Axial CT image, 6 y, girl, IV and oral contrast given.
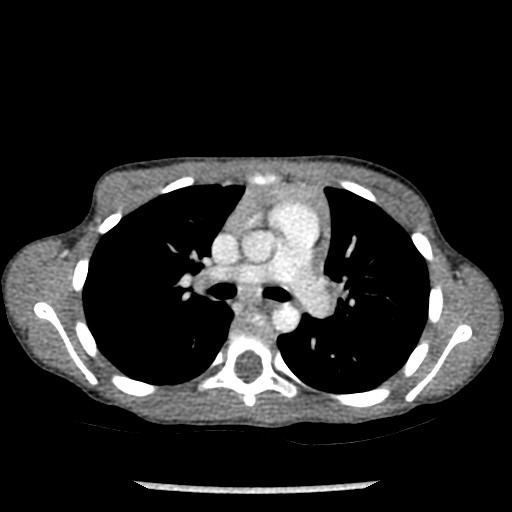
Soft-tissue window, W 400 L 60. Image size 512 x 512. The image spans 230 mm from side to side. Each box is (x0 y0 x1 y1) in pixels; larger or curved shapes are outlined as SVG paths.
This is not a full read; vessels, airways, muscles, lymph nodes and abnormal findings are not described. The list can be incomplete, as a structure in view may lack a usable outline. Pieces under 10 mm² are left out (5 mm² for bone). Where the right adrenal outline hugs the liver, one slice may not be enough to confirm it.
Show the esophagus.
At (238 287 260 305).
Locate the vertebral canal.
Outline M248 350L256 352L261 357L263 363V369L258 377L249 381L241 379L234 370V364L238 357Z.
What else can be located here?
Right lung: outline M191 186H239L243 192L211 240L207 248L209 253L200 256L194 247L187 249V259L198 267V271H185L163 289L180 288L181 302H186L194 294L211 302H223L232 316L223 342L202 371L176 383H149L130 376L101 351L86 317L84 285L94 251L105 234L123 218L156 198Z with a hole M165 241L184 253L181 256L171 253Z; (210 284 235 299); area 42.1 cm²
Left lung: outline M328 188L345 190L370 202L398 225L421 255L429 287L425 322L407 358L374 387L349 393L309 385L288 366L278 346V338L295 331L304 315L325 320L338 308L356 305V299L350 295L352 287L347 285L351 276L344 273L336 280L325 269L332 243Z with a hole M353 233L358 241L352 255L346 259L343 253Z with a hole M309 335L317 338L315 352L309 349Z; area 34.9 cm²
Bone: outline M39 302H44L52 308L76 355L95 378L96 382L94 384H92L87 379L85 374L73 360L57 328L49 320L40 318L36 315L34 311V306Z; (72 261 87 289); (76 323 95 355); (98 213 120 232); outline M116 376L126 377L131 380L147 384L151 387V391L141 396L129 394L121 390L114 383L113 380Z; (162 177 193 192); outline M241 336L257 340L269 351L271 355L270 365L273 372L288 384L295 387V393L292 396L283 395L275 389H265L253 395L255 401L250 406L244 401L243 397L245 395L243 393H239L231 388L223 386L203 388L201 386L206 380L217 375L222 370L226 364L227 352L233 338Z with a hole M246 349H252L257 353L261 357L263 365L262 374L249 384L239 379L233 371L237 355Z; (214 354 220 363); (252 178 264 182); outline M278 353L285 365L296 379H294L276 367L274 361Z; outline M377 389H384L387 392V395L381 401L369 406L356 407L345 403L341 399V396L368 392Z; (342 182 374 200); (405 344 427 375); outline M463 324L469 326L471 329L470 337L467 340L458 342L454 345L448 352L445 359L433 377L410 401L407 400L406 396L432 370L438 362L457 327Z; (412 234 432 258); (429 287 442 321)
Body surface (skin): outline M313 154L360 158L404 177L424 197L447 240L493 284L502 310L493 349L478 374L450 397L400 415L362 423H312L275 428L167 425L148 421L94 399L39 366L19 343L1 303V268L27 244L76 224L85 214L97 183L108 171L131 162L180 156Z